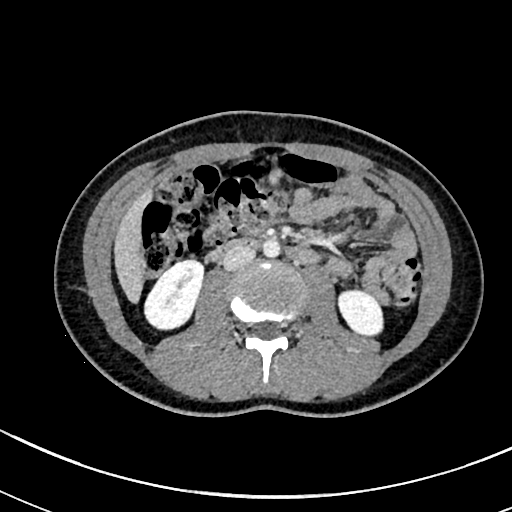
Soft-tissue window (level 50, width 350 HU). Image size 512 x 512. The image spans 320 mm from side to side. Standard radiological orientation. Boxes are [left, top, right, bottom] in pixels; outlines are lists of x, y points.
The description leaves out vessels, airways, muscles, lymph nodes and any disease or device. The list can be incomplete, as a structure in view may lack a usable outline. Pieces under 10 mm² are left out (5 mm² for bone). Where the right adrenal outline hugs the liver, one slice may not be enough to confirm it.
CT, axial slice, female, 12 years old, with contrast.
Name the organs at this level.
Liver, large intestine, right kidney, duodenum, small intestine, spinal canal and left kidney.
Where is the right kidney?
Outline 184,260 198,261 204,269 193,311 179,327 165,331 156,329 144,315 146,297 157,279 168,268; 11.8 cm².
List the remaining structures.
Liver: outline 149,188 153,189 151,199 143,206 139,216 138,253 142,275 142,289 138,302 134,304 124,293 116,274 113,255 114,239 120,221 127,209; 9.2 cm²
Large intestine: outline 207,162 216,163 222,176 202,203 207,242 205,252 198,257 177,259 155,278 145,281 140,255 140,224 145,206 153,199 157,186 163,180 181,170; outline 260,178 265,178 273,188 279,188 288,194 289,204 283,211 278,211 268,206 266,199 267,192 257,182; [381, 256, 422, 309]; 32.3 cm²
Duodenum: outline 237,238 252,238 259,240 262,243 262,246 259,250 255,250 242,245 234,245 229,248 223,255 221,265 214,264 206,258 211,251; 2.3 cm²
Small intestine: outline 278,150 330,162 356,173 391,200 395,209 406,217 418,251 380,267 379,277 388,295 389,306 384,306 366,290 360,283 360,277 368,258 387,251 391,246 350,237 351,233 365,230 372,224 378,212 372,207 353,207 317,224 280,222 256,234 237,235 215,247 209,245 206,218 211,211 211,197 225,179 229,166 251,155 with a hole 262,175 274,186 283,187 290,193 291,203 285,212 276,212 265,204 266,193 256,183; outline 289,245 312,248 348,260 352,263 354,267 354,272 349,278 344,280 332,274 321,264 291,259 283,253 283,249; 54.1 cm²
Spinal canal: [252, 321, 280, 339]
Left kidney: [338, 289, 383, 335]; 6.3 cm²
Bones: outline 235,297 238,297 251,309 257,312 271,312 275,314 281,314 284,316 290,314 291,316 289,318 284,317 280,321 270,319 264,319 255,322 244,321 234,313 231,307 231,303; outline 283,336 287,339 287,347 285,349 279,347 272,353 268,377 267,381 265,382 263,380 262,356 255,348 249,349 246,347 246,338 256,337 264,341 270,341
Skin surface: outline 231,110 320,116 369,132 417,160 455,200 479,248 483,269 482,303 466,344 426,383 385,405 339,417 309,417 266,409 222,417 199,417 169,411 131,395 104,376 76,346 60,317 54,293 56,247 75,201 100,170 134,144 187,120